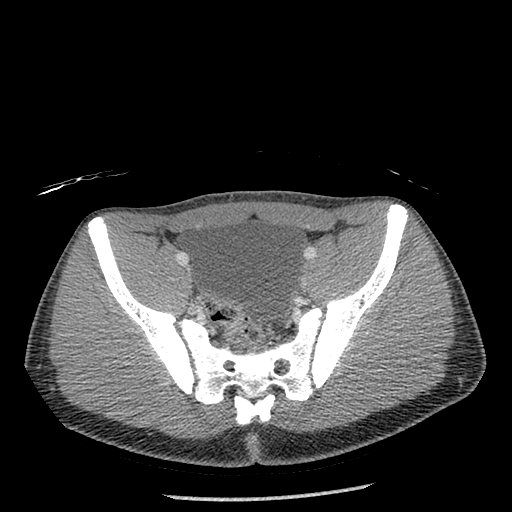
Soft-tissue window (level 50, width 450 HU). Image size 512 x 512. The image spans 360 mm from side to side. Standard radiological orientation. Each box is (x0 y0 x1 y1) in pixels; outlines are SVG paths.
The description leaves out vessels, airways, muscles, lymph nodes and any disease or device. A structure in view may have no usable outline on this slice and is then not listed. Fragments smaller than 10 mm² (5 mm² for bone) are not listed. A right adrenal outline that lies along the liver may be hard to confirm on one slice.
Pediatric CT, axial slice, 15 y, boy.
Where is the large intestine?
Outline M200 297L225 306L255 321L260 325L264 332L263 345L249 350L232 349L229 347L222 336L210 323L198 301V298Z.
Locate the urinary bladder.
Outline M247 221L291 226L306 235L293 301L289 310L279 317H251L203 294L194 282L189 256L177 240L179 234L186 230Z.
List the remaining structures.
- Skeleton: outline M394 204L405 209L407 218L391 277L369 309L361 315L328 378L319 387L312 382L311 393L301 400L287 397L285 390L276 383L269 384L253 396L237 383H228L218 402L204 403L195 395L199 382L195 372L192 390L185 392L158 359L144 331L113 296L88 232L90 221L101 218L119 273L129 292L142 305L171 314L180 336L181 322L192 320L205 329L208 341L215 348L237 356L256 355L293 341L302 318L310 310L318 308L322 313L319 319L323 321L330 301L348 296L366 283L383 249L388 211Z with a hole M280 358L290 362L289 371L283 376L273 371L274 362Z with a hole M228 359L234 362L229 371L223 367Z; (234 395 274 424)
- Outer skin contour: outline M238 190H289L324 196H389L411 206L445 251L475 317L485 364L473 389L459 401L390 438L344 455L299 465L221 469L174 463L100 443L64 424L28 371L26 347L46 284L80 223L103 208L162 206L205 194Z